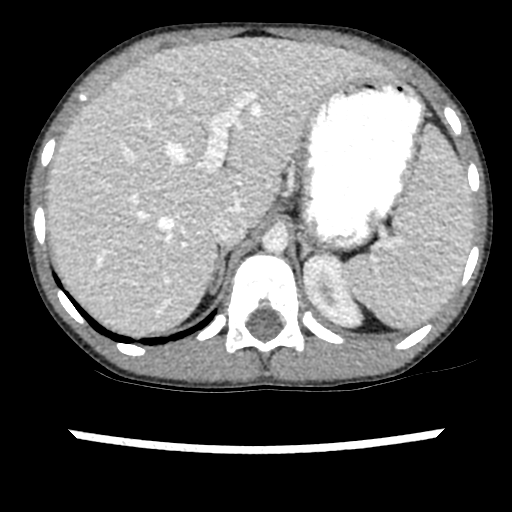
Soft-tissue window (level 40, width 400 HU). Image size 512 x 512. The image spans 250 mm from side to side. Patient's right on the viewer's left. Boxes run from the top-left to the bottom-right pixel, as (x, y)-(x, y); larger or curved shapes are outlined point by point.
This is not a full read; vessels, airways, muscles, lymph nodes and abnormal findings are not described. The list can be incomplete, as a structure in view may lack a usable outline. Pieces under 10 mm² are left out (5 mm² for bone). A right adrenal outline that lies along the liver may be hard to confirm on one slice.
CT, axial slice, 8-year-old boy, IV contrast given.
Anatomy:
[{"structure": "liver", "location": ["outline (233, 38) (321, 44) (371, 59) (395, 74) (343, 79) (326, 87) (314, 99) (297, 144) (279, 176) (276, 195) (263, 219) (249, 226) (240, 214) (225, 211) (212, 220) (210, 229) (216, 252) (207, 287) (184, 319) (153, 333) (132, 332) (108, 325) (92, 315) (72, 295) (54, 259) (48, 202) (54, 165) (64, 136) (96, 96) (146, 58) (176, 46)"]},
{"structure": "right lung", "location": ["outline (90, 320) (98, 324) (105, 331) (121, 336) (128, 340) (120, 341) (112, 338) (108, 334) (94, 328)", "(185, 323)-(202, 332)"]},
{"structure": "right adrenal", "location": ["(210, 257)-(224, 294)"]},
{"structure": "vertebral canal", "location": ["(246, 308)-(281, 341)"]},
{"structure": "left adrenal", "location": ["(299, 246)-(323, 259)"]},
{"structure": "stomach", "location": ["outline (393, 77) (412, 87) (424, 105) (419, 142) (407, 179) (393, 207) (367, 242) (341, 251) (320, 248) (309, 239) (301, 211) (300, 141) (310, 110) (324, 91) (339, 82)"]},
{"structure": "left kidney", "location": ["outline (325, 252) (334, 254) (341, 260) (345, 285) (363, 314) (362, 323) (356, 327) (342, 327) (327, 320) (316, 310) (307, 295) (303, 278) (304, 264) (312, 255)"]},
{"structure": "spleen", "location": ["outline (428, 123) (442, 133) (463, 170) (473, 205) (473, 236) (457, 286) (445, 305) (422, 323) (396, 328) (380, 321) (351, 292) (345, 280) (344, 265) (364, 254) (387, 252) (405, 242) (403, 234) (393, 231) (391, 221) (415, 167) (423, 130)"]},
{"structure": "bone", "location": ["(34, 207)-(46, 243)", "(41, 140)-(54, 165)", "outline (59, 291) (61, 291) (72, 304) (83, 320) (82, 322) (77, 321) (66, 311) (57, 295)", "(117, 343)-(144, 356)", "(197, 315)-(225, 340)", "outline (257, 255) (279, 258) (291, 270) (298, 301) (297, 324) (303, 338) (301, 350) (285, 345) (278, 345) (267, 351) (255, 346) (244, 346) (232, 352) (226, 349) (229, 331) (228, 308) (234, 277) (243, 262) with a hole (264, 297) (269, 299) (272, 307) (286, 321) (278, 335) (265, 343) (253, 337) (244, 325) (247, 315) (258, 305) (258, 300)", "outline (308, 311) (319, 324) (339, 336) (342, 339) (342, 341) (340, 343) (333, 343) (318, 337) (303, 322) (304, 314)", "(396, 325)-(431, 349)", "(444, 108)-(461, 134)", "(462, 247)-(478, 284)", "(467, 164)-(479, 190)"]},
{"structure": "body surface (skin)", "location": ["outline (203, 22) (326, 24) (367, 32) (417, 58) (446, 86) (467, 114) (489, 175) (492, 203) (489, 254) (479, 285) (460, 321) (428, 355) (408, 370) (378, 381) (334, 387) (257, 386) (205, 392) (143, 383) (122, 377) (90, 357) (63, 330) (44, 303) (28, 259) (23, 222) (26, 170) (44, 124) (78, 76) (113, 47) (154, 28)"]}]